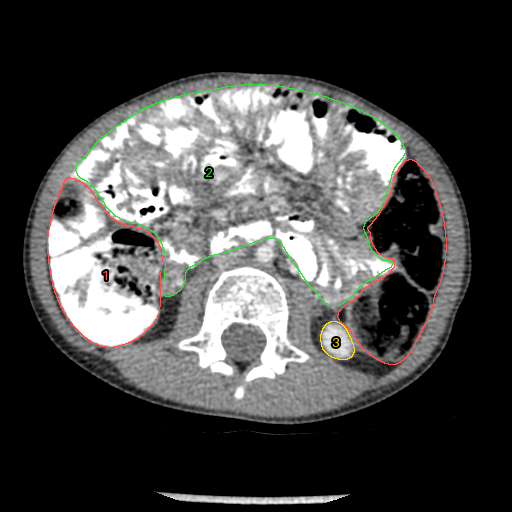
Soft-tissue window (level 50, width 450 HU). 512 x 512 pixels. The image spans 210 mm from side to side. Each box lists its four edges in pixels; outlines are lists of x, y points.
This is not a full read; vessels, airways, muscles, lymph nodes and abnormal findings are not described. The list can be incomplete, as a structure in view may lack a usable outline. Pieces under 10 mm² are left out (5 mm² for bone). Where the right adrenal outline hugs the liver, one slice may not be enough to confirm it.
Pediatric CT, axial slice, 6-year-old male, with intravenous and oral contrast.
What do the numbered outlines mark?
1: large intestine
2: small intestine
3: left kidney
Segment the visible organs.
- Large intestine: outline (68, 177) (84, 183) (112, 218) (149, 232) (160, 246) (159, 313) (142, 335) (128, 343) (106, 347) (88, 340) (66, 317) (54, 292) (47, 236) (57, 196); outline (408, 159) (416, 161) (433, 183) (444, 221) (446, 251) (443, 273) (427, 321) (408, 355) (396, 364) (388, 364) (365, 351) (337, 315) (341, 307) (353, 300) (363, 288) (394, 266) (391, 258) (376, 251) (367, 227) (388, 198) (399, 166)
- Small intestine: outline (242, 84) (283, 86) (343, 102) (382, 122) (398, 136) (405, 148) (403, 157) (392, 172) (381, 207) (363, 227) (371, 249) (383, 260) (391, 260) (392, 265) (360, 286) (339, 305) (329, 305) (318, 296) (281, 243) (274, 238) (261, 239) (203, 259) (186, 271) (179, 291) (165, 296) (165, 256) (157, 236) (142, 225) (115, 216) (94, 188) (76, 173) (76, 164) (94, 144) (138, 111) (175, 96)
- Left kidney: left=320, top=321, right=354, bottom=359
- Bones: outline (242, 267) (262, 271) (281, 287) (288, 311) (286, 337) (292, 346) (308, 356) (302, 362) (287, 361) (284, 371) (272, 378) (261, 376) (246, 381) (247, 374) (262, 363) (261, 355) (267, 342) (260, 327) (252, 323) (233, 321) (221, 333) (225, 351) (222, 361) (231, 367) (229, 375) (213, 372) (209, 366) (202, 367) (196, 351) (181, 349) (178, 345) (200, 331) (209, 292) (222, 272); left=235, top=386, right=243, bottom=398
- Skin surface: outline (220, 71) (299, 76) (346, 90) (421, 135) (445, 162) (457, 184) (469, 223) (471, 267) (467, 289) (453, 326) (442, 350) (421, 375) (373, 405) (337, 418) (302, 425) (259, 424) (163, 407) (130, 395) (75, 363) (51, 340) (34, 312) (23, 272) (24, 233) (36, 191) (59, 153) (83, 128) (115, 106) (173, 80)